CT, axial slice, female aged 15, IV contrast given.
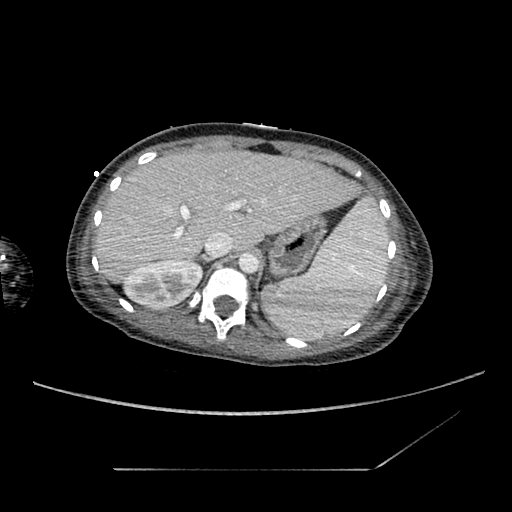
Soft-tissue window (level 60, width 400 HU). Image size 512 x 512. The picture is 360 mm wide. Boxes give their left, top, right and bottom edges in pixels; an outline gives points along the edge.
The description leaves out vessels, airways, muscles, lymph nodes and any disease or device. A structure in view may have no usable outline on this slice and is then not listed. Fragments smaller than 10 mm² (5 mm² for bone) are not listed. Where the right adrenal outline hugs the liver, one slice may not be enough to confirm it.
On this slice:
Spinal canal: left=215, top=297, right=235, bottom=313
Liver: outline (191, 150) (239, 150) (294, 158) (359, 186) (361, 192) (341, 205) (267, 235) (255, 245) (234, 250) (227, 241) (219, 240) (193, 257) (142, 262) (126, 273) (119, 283) (110, 281) (96, 255) (96, 241) (109, 198) (133, 170) (160, 157); 103.2 cm²
Spleen: outline (366, 194) (375, 198) (387, 233) (386, 269) (373, 303) (356, 322) (331, 337) (306, 340) (285, 334) (268, 319) (261, 302) (262, 289) (273, 282) (303, 274) (323, 241); 51.7 cm²
Stomach: left=268, top=215, right=326, bottom=279; 12.0 cm²
Right adrenal gland: left=197, top=257, right=213, bottom=264
Right kidney: outline (163, 260) (190, 260) (195, 262) (202, 269) (200, 281) (184, 299) (167, 307) (146, 307) (130, 299) (123, 289) (123, 283) (128, 273) (141, 265); 14.8 cm²
Bones: left=1, top=255, right=4, bottom=259; left=92, top=256, right=98, bottom=270; left=94, top=211, right=102, bottom=225; left=110, top=177, right=121, bottom=190; left=119, top=299, right=132, bottom=311; left=138, top=152, right=155, bottom=164; left=190, top=292, right=199, bottom=306; outline (221, 268) (230, 268) (239, 272) (246, 281) (246, 303) (244, 307) (245, 320) (242, 324) (232, 325) (225, 332) (225, 337) (222, 339) (218, 337) (216, 326) (210, 319) (206, 317) (202, 321) (199, 319) (203, 302) (202, 293) (211, 276) with a hole (223, 293) (227, 293) (234, 297) (241, 303) (241, 305) (232, 316) (222, 321) (214, 313) (212, 300); left=286, top=337, right=305, bottom=347; left=344, top=323, right=360, bottom=335; left=377, top=285, right=386, bottom=300; left=379, top=200, right=390, bottom=217; left=388, top=241, right=396, bottom=258
Skin surface: left=0, top=239, right=32, bottom=309; outline (202, 122) (263, 124) (331, 138) (360, 152) (387, 177) (421, 227) (432, 260) (431, 282) (425, 298) (388, 345) (366, 357) (332, 365) (266, 367) (184, 353) (141, 341) (94, 316) (79, 303) (68, 281) (66, 254) (76, 213) (94, 178) (117, 155) (140, 140) (168, 128)